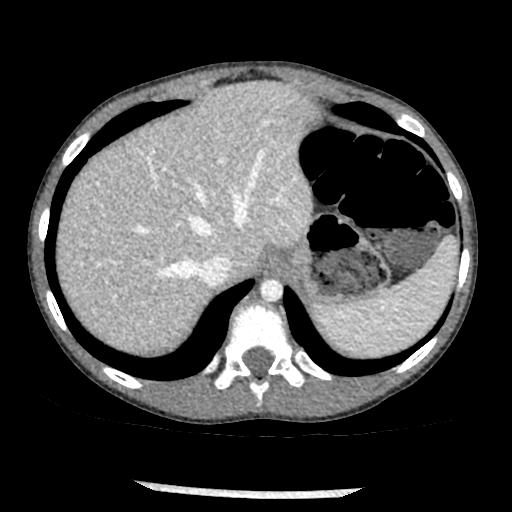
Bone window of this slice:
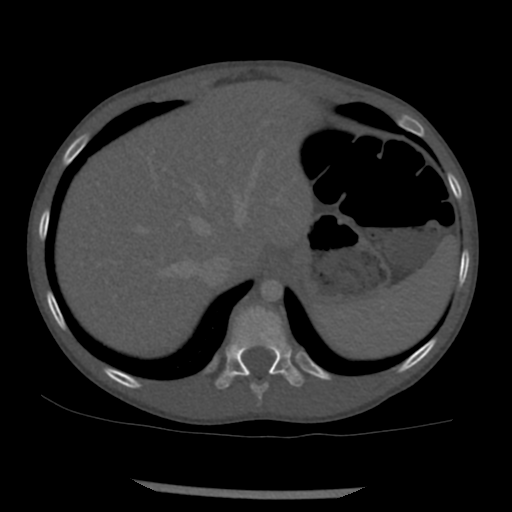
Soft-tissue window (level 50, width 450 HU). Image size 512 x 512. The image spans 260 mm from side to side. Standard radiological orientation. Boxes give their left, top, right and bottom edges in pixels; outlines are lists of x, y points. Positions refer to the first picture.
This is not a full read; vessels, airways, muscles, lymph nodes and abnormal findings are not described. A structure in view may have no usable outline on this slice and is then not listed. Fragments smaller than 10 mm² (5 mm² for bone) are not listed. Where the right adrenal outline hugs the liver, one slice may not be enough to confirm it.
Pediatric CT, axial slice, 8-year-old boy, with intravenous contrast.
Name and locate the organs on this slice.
- Right lung: outline (170, 101) (183, 103) (132, 127) (85, 160) (71, 178) (63, 196) (53, 242) (57, 285) (77, 323) (104, 346) (140, 360) (173, 354) (192, 337) (208, 307) (221, 294) (247, 280) (252, 282) (249, 290) (232, 307) (225, 336) (202, 369) (176, 379) (149, 379) (99, 359) (74, 336) (50, 286) (44, 256) (52, 200) (64, 171) (115, 117) (141, 104)
- Liver: outline (252, 81) (287, 86) (310, 101) (321, 114) (303, 132) (294, 150) (295, 164) (310, 195) (309, 215) (299, 239) (291, 245) (267, 243) (255, 261) (234, 276) (230, 274) (232, 262) (223, 256) (202, 261) (177, 261) (158, 268) (155, 275) (160, 278) (197, 277) (212, 288) (187, 334) (173, 347) (155, 354) (127, 351) (104, 341) (77, 315) (59, 276) (58, 234) (70, 190) (96, 155) (125, 136) (191, 109) (219, 88)
- Spinal canal: outline (253, 348) (265, 349) (272, 355) (273, 361) (270, 367) (265, 371) (253, 372) (248, 369) (244, 364) (244, 354) (248, 350)
- Esophagus: outline (271, 251) (279, 251) (287, 254) (289, 257) (289, 266) (286, 268) (265, 267) (263, 264) (264, 256)
- Left lung: outline (287, 288) (296, 296) (313, 329) (323, 343) (332, 352) (346, 360) (383, 360) (408, 351) (423, 341) (404, 359) (386, 369) (362, 375) (333, 373) (319, 365) (292, 334) (288, 314) (284, 306) (284, 291); outline (353, 102) (362, 102) (384, 112) (403, 131) (410, 133) (420, 139) (426, 145) (427, 149) (403, 133) (393, 133) (385, 129) (379, 129) (371, 125) (361, 123) (350, 117) (341, 115) (335, 111) (336, 107)
- Stomach: outline (321, 212) (335, 214) (347, 221) (383, 259) (390, 274) (383, 288) (361, 299) (343, 302) (321, 301) (309, 295) (300, 271) (293, 264) (293, 255) (302, 246) (309, 221)
- Large intestine: outline (320, 122) (405, 140) (424, 154) (438, 171) (452, 202) (455, 222) (420, 265) (412, 269) (398, 267) (387, 259) (373, 238) (313, 196) (298, 166) (297, 150) (304, 134)
- Spleen: outline (449, 234) (456, 242) (451, 287) (439, 314) (416, 340) (391, 353) (361, 357) (343, 350) (328, 337) (314, 313) (313, 303) (350, 304) (395, 286) (416, 272)
- Skeleton: left=38, top=210, right=49, bottom=238; left=46, top=293, right=64, bottom=327; left=63, top=134, right=87, bottom=164; left=105, top=368, right=139, bottom=387; left=209, top=360, right=216, bottom=369; outline (255, 306) (269, 310) (279, 317) (285, 340) (291, 349) (291, 363) (303, 379) (300, 385) (292, 385) (281, 374) (269, 371) (275, 356) (262, 345) (254, 345) (242, 354) (242, 361) (249, 371) (247, 375) (235, 376) (224, 388) (219, 388) (216, 385) (216, 381) (226, 367) (226, 348) (232, 338) (236, 318) (243, 310); left=251, top=384, right=267, bottom=397; outline (299, 352) (303, 352) (329, 377) (327, 379) (321, 379) (303, 370) (295, 357) (296, 354); left=399, top=115, right=423, bottom=135; outline (431, 340) (434, 340) (434, 344) (426, 355) (408, 369) (404, 371) (399, 370) (399, 367) (411, 355); left=448, top=174, right=461, bottom=197; left=458, top=251, right=469, bottom=284
- Outer skin contour: outline (259, 60) (294, 62) (332, 72) (400, 100) (425, 119) (458, 164) (471, 195) (477, 234) (473, 293) (455, 335) (435, 363) (413, 383) (364, 411) (315, 423) (269, 419) (216, 425) (179, 422) (149, 413) (110, 393) (89, 378) (60, 345) (44, 318) (32, 284) (28, 251) (32, 209) (42, 182) (63, 144) (77, 126) (108, 99) (145, 82) (198, 66)